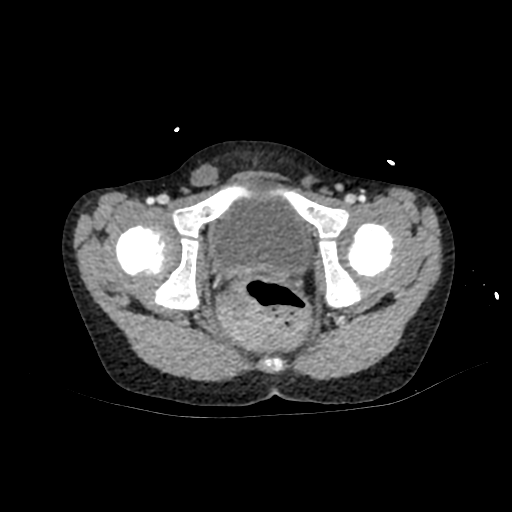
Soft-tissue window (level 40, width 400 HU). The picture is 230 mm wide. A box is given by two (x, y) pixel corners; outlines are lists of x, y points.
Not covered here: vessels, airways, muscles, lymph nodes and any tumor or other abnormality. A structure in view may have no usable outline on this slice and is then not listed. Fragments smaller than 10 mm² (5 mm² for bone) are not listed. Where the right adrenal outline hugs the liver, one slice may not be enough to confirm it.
Axial CT image, boy, 5 years old, IV contrast given.
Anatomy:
| Label | Position |
|---|---|
| Urinary bladder | outline (264, 195) (281, 196) (294, 209) (309, 244) (307, 265) (293, 274) (260, 265) (236, 269) (219, 267) (210, 251) (210, 240) (218, 219) (236, 198); about 12.7 cm² on this slice |
| Rectum | outline (251, 276) (266, 276) (283, 281) (307, 301) (311, 324) (302, 342) (294, 349) (272, 353) (249, 352) (234, 343) (222, 329) (215, 312) (216, 296) (232, 282); about 12.0 cm² on this slice |
| Gonad (testis) | (189, 164)-(218, 186); about 1.1 cm² on this slice |
| Right femoral head | (117, 226)-(163, 274); about 3.8 cm² on this slice |
| Left femoral head | (348, 224)-(392, 275); about 3.7 cm² on this slice |
| Other bones | outline (183, 238) (194, 240) (198, 244) (195, 264) (195, 292) (198, 303) (191, 309) (170, 308) (155, 301) (156, 291) (169, 278) (181, 262) (181, 240); outline (229, 187) (242, 188) (245, 190) (246, 194) (235, 198) (216, 218) (204, 222) (198, 228) (197, 237) (179, 232) (173, 218) (173, 215) (177, 210) (195, 205); (274, 359)-(281, 368); outline (284, 192) (294, 192) (320, 205) (333, 209) (344, 210) (348, 215) (346, 224) (336, 236) (323, 238) (320, 237) (318, 229) (300, 215) (283, 194); outline (321, 241) (335, 242) (337, 261) (359, 290) (360, 298) (357, 301) (349, 305) (343, 305) (339, 307) (331, 305) (328, 302) (326, 297) (327, 285) (324, 263) (320, 248) |
| Outer skin contour | outline (237, 140) (283, 144) (341, 172) (410, 186) (430, 195) (442, 208) (451, 229) (454, 248) (449, 295) (421, 363) (408, 382) (396, 391) (374, 400) (348, 404) (274, 399) (242, 407) (199, 407) (130, 391) (105, 369) (80, 315) (64, 268) (62, 238) (71, 209) (89, 192) (161, 176) (209, 146) |